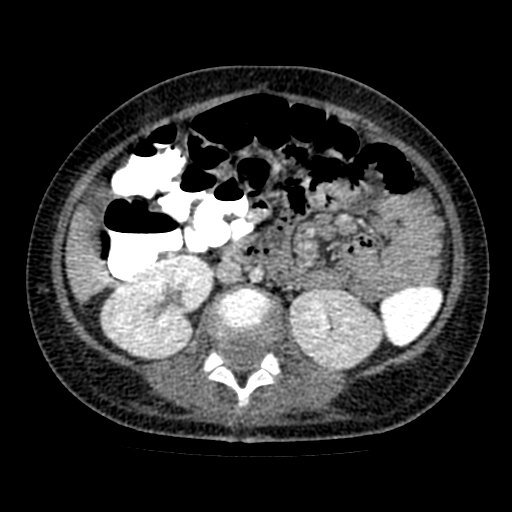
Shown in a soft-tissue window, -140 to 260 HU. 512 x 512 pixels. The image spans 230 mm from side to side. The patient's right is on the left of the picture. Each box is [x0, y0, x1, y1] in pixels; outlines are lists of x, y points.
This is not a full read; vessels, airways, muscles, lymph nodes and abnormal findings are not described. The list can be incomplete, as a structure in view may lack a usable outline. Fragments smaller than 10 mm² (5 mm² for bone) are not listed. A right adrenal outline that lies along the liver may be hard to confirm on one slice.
CT, axial slice, boy aged 3, with intravenous and oral contrast.
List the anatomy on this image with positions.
| Label | Position |
|---|---|
| Liver | outline 79,202 84,202 93,215 96,225 96,259 98,263 104,265 109,276 109,284 106,288 82,302 77,302 74,298 65,267 70,221 72,212 |
| Large bowel | outline 169,123 178,126 177,145 188,160 177,179 179,189 190,194 209,192 221,202 238,201 246,196 248,211 245,217 254,223 254,229 210,252 174,253 149,263 126,280 115,279 99,258 97,249 102,212 113,193 110,176 114,169 127,161 134,144 155,127; outline 418,286 436,287 441,290 440,305 430,322 416,339 404,345 396,345 387,338 384,332 380,302 383,298 398,290 |
| Right kidney | outline 179,255 202,259 212,273 211,292 202,304 186,315 192,329 191,339 180,351 164,358 148,359 126,353 102,330 100,312 105,300 142,270 160,260 |
| Small bowel | outline 256,92 293,98 340,114 390,141 406,155 431,192 443,222 445,264 438,281 400,287 374,303 363,301 342,287 284,292 271,282 258,262 233,252 240,241 257,228 249,216 249,198 244,194 238,199 222,200 209,190 184,190 180,186 180,177 190,159 179,139 182,125 194,114 230,98 |
| Left kidney | outline 318,289 343,290 379,319 381,342 354,367 331,369 312,362 302,352 292,334 288,313 290,303 301,292 |
| Bone | outline 212,353 215,353 221,358 222,362 220,365 231,373 236,384 241,389 246,386 249,378 261,368 261,363 268,354 271,354 275,358 279,371 272,378 273,381 271,383 259,385 254,388 248,395 247,402 240,405 238,394 231,386 222,381 217,381 208,377 204,367 207,359; [218, 289, 268, 327] |
| Body surface (skin) | outline 229,65 319,68 342,74 381,92 412,114 441,142 473,192 485,229 489,259 487,307 481,333 469,362 449,391 431,408 400,427 356,438 287,443 226,443 145,433 117,424 80,401 58,379 39,347 28,311 26,261 38,207 61,164 98,122 136,94 180,74 |